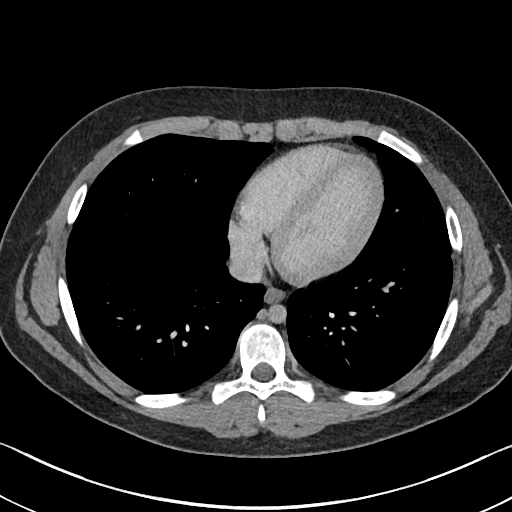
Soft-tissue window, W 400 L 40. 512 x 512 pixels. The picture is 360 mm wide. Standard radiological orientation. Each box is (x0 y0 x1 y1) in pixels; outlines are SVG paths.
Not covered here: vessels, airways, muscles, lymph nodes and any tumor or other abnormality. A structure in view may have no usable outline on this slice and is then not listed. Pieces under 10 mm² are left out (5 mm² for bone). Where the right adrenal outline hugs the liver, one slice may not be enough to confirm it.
Axial CT, boy aged 13, with contrast.
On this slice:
Right lung: outline M165 134L263 142L271 147V152L255 166L236 192L225 235L229 247L225 260L227 272L238 282L260 284L265 290L262 305L242 327L231 356L218 371L181 391L149 393L117 375L86 340L70 294L66 250L86 195L100 173L133 146Z with a hole M173 329L178 334L172 341L169 333Z
Heart: outline M326 141L362 150L378 167L382 177L381 207L358 254L344 267L313 279L305 287L278 282H247L233 276L229 269L230 217L251 176L298 146Z
Vertebral canal: outline M262 362L268 364L272 370V375L269 379H259L253 374L254 368Z
Esophagus: outline M271 287L281 290L285 294L283 299L274 304L266 302L264 298L267 290Z
Left lung: outline M359 137L394 150L423 175L441 207L451 249V286L447 303L427 350L400 377L378 389L366 391L339 387L309 371L292 352L286 322L288 299L297 290H307L350 268L366 247L380 219L386 200V178L378 155L361 145L357 141Z with a hole M388 276L396 284L385 294L379 289L387 282Z with a hole M349 309L358 314L349 316L347 314Z
Bone: outline M60 279L64 282L71 300V304L77 322L80 342L70 329L62 309L58 291V284Z; outline M84 185L85 195L81 206L75 218L71 222H69L67 216L70 204L76 192Z; (126 131 141 143); outline M164 394H175L183 401L166 407L154 408L145 406L136 400L138 397L143 395Z; outline M259 324L269 326L278 333L285 352L283 371L291 381L309 384L313 393L310 401L282 389L274 391L264 399L250 391L242 390L217 404L214 402L212 395L217 385L237 380L242 376L240 339L246 330Z with a hole M260 361L267 362L276 371V377L272 381L261 383L249 376L252 368Z; (258 406 264 420); outline M379 391L391 392L393 394V397L383 403L375 405L355 404L344 399V397L351 392Z; outline M382 132H386L412 148L418 154L420 161H414L402 154L398 150L379 141L378 139Z; outline M454 300L457 303V311L451 331L441 349L435 356L431 357L434 348V341L438 330L450 304Z; outline M449 208L455 214L460 227L462 244L459 249L452 246L448 233L446 215Z
Body surface (skin): outline M170 86L364 88L420 104L456 129L483 159L511 201L510 374L463 409L407 433L364 447L301 457H228L172 449L88 415L41 383L1 343V232L45 156L74 124L96 108L122 96Z